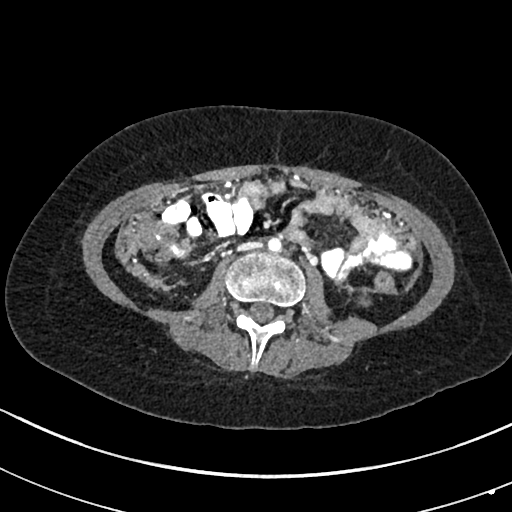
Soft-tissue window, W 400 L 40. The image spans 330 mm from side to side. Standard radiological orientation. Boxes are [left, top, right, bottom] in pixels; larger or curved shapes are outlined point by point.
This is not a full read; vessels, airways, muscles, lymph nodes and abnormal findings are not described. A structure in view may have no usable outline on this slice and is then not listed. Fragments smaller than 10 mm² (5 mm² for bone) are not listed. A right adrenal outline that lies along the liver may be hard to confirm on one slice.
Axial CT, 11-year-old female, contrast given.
Anatomy:
| Label | Position |
|---|---|
| Large bowel | [136, 212, 188, 262]; [375, 271, 393, 289] |
| Small bowel | outline 178,200 187,200 189,202 191,207 191,214 197,217 202,229 202,233 199,236 190,236 187,232 186,224 184,222 172,225 163,221 162,213 164,209 168,205; outline 256,179 263,183 280,180 285,183 287,189 285,192 272,195 265,200 265,206 253,214 250,227 245,234 219,237 206,211 206,204 202,200 201,195 204,192 212,191 228,201 234,201 242,183 246,180 253,181; outline 319,189 333,196 346,198 371,219 382,219 411,254 412,268 397,272 377,265 361,264 352,268 341,284 334,284 323,271 319,257 321,251 328,248 349,249 357,230 345,217 335,213 311,214 302,227 313,241 311,246 295,243 283,235 283,230 291,219 292,209 302,201 312,200; [289, 179, 308, 189] |
| Bone | outline 252,254 286,258 296,263 305,278 306,289 302,297 291,305 279,305 265,299 246,301 237,299 226,285 225,274 243,257; outline 242,314 246,317 251,318 260,327 278,320 281,320 285,325 283,331 279,333 274,333 268,338 257,362 255,361 252,363 252,342 249,332 239,327 236,323 237,317 |
| Body surface (skin) | outline 220,105 362,114 399,126 439,151 475,194 510,262 510,359 483,377 374,419 333,429 290,431 228,430 154,417 106,399 34,359 12,331 2,293 14,252 38,211 90,151 120,130 159,114 |